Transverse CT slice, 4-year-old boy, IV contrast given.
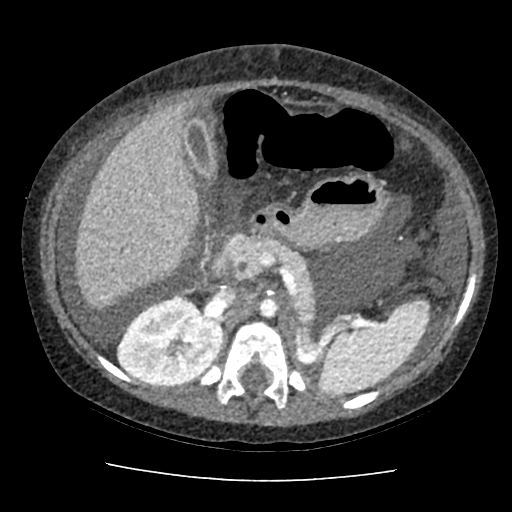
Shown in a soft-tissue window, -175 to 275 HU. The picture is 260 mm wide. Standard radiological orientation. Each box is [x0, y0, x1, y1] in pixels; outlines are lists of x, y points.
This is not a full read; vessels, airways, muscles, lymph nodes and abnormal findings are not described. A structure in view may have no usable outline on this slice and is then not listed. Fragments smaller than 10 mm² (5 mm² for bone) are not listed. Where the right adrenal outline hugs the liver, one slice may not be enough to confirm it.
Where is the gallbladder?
Outline 195,117 198,117 203,122 211,138 215,159 215,170 214,174 210,177 205,177 195,170 188,157 184,144 184,129 186,122 190,118; 3.6 cm².
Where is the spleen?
Outline 420,299 428,301 430,318 417,346 397,370 378,383 352,393 327,395 320,391 318,379 335,337 344,332 377,326 400,304; 15.6 cm².
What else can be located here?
- Spinal canal: [244, 369, 264, 388]
- Liver: outline 197,95 202,100 181,127 183,154 193,176 199,202 199,218 189,249 178,267 164,279 111,307 94,309 80,291 74,267 76,231 88,190 106,156 126,133 155,111; 46.1 cm²
- Stomach: outline 347,173 370,174 385,189 386,211 372,235 360,241 324,243 307,251 292,246 277,234 268,217 268,204 281,202 296,208 313,184; 16.8 cm²
- Pancreas: outline 252,235 279,240 304,258 315,294 316,311 311,333 311,338 315,342 314,348 306,351 303,347 301,329 293,305 297,294 294,278 282,264 277,263 271,253 264,251 259,255 258,263 263,269 261,273 238,281 230,277 230,261 235,248; 8.8 cm²
- Duodenum: outline 234,232 242,232 246,236 233,248 231,252 229,257 227,275 222,279 213,281 210,277 210,273 216,255 224,242; outline 263,207 265,208 265,215 267,221 275,234 274,237 254,233 250,230 248,226 251,215 255,211; 3.3 cm²
- Large intestine: outline 247,86 267,91 294,111 328,112 341,106 354,106 376,114 390,126 395,136 396,155 392,165 379,172 352,168 292,172 261,164 257,177 242,195 226,195 220,181 222,101 229,92; 31.8 cm²
- Right kidney: outline 177,296 186,297 202,315 219,321 222,338 217,355 205,371 182,384 155,385 140,380 120,365 118,344 138,314 153,304; 17.9 cm²
- Bones: outline 99,357 103,358 120,370 129,378 129,381 114,375 106,369 99,360; [201, 366, 221, 384]; outline 254,323 263,323 279,336 287,375 289,376 295,371 304,383 305,387 299,390 289,382 290,378 287,377 287,392 283,407 278,407 276,401 264,393 273,381 273,372 260,361 249,361 238,370 237,380 244,390 243,393 231,395 225,403 220,400 218,386 222,381 225,364 236,334 243,326; [344, 392, 377, 408]; outline 472,276 475,277 475,280 469,303 461,318 456,323 455,322 458,311 464,299
- Skin surface: outline 250,44 289,44 320,50 362,64 399,83 440,114 464,140 483,172 493,203 497,226 493,289 479,338 461,374 447,392 431,404 385,425 340,439 272,445 209,442 165,433 107,411 75,393 59,377 40,341 26,292 21,240 26,201 40,167 61,136 102,99 152,70 202,52